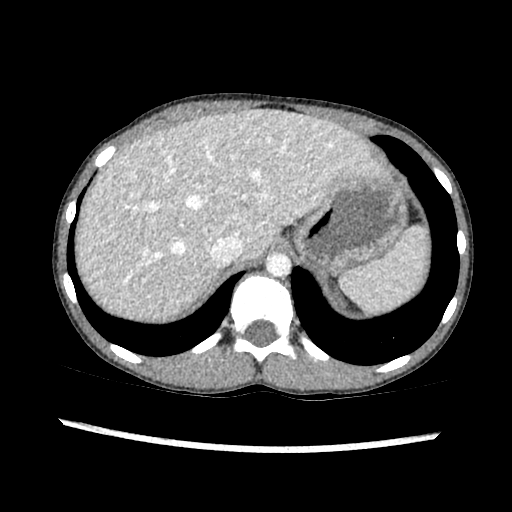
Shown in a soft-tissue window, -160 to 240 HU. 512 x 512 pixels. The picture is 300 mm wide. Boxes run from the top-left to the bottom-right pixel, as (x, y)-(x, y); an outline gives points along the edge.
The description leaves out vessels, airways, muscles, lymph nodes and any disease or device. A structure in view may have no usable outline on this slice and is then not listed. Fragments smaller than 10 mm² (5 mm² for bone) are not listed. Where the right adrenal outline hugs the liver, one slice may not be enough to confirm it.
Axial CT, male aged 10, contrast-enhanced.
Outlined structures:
Right lung: outline (71, 236) (73, 263) (81, 286) (89, 299) (108, 316) (147, 326) (173, 324) (197, 312) (227, 280) (237, 275) (238, 279) (231, 288) (227, 311) (211, 334) (177, 353) (147, 355) (113, 343) (88, 320) (78, 300) (68, 271). Liver at outline (254, 109) (294, 112) (336, 124) (362, 138) (368, 144) (372, 157) (386, 168) (390, 176) (366, 169) (346, 173) (335, 181) (315, 208) (283, 226) (265, 249) (251, 259) (240, 258) (243, 242) (238, 237) (220, 238) (210, 251) (215, 271) (209, 283) (191, 304) (175, 315) (160, 320) (141, 320) (103, 308) (86, 288) (76, 254) (82, 206) (101, 172) (122, 150) (146, 136) (198, 118). Right adrenal gland at outline (218, 271) (219, 275) (213, 285) (209, 291) (204, 296) (201, 297). Spinal canal at (246, 320)-(276, 345). Left lung: outline (378, 136) (396, 138) (408, 146) (449, 195) (457, 228) (455, 245) (459, 268) (455, 290) (433, 332) (408, 353) (381, 363) (363, 365) (334, 357) (311, 339) (294, 304) (292, 272) (296, 267) (307, 272) (328, 307) (338, 316) (354, 322) (391, 314) (422, 293) (432, 269) (430, 222) (408, 176) (373, 140). Stomach: outline (353, 172) (372, 172) (393, 181) (404, 197) (406, 220) (398, 235) (384, 249) (334, 272) (304, 255) (295, 243) (294, 233) (322, 206) (337, 182). The left adrenal gland is at outline (332, 280) (341, 292) (347, 305) (343, 306) (335, 295) (334, 286) (331, 281). Spleen: outline (417, 224) (425, 228) (428, 240) (428, 262) (423, 282) (413, 295) (398, 305) (374, 315) (367, 313) (341, 288) (338, 281) (340, 275) (348, 269) (381, 258) (407, 229). The bones are at (63, 274)-(75, 302); (65, 202)-(75, 222); (95, 146)-(114, 166); (110, 344)-(140, 363); (192, 333)-(220, 354); outline (252, 276) (267, 277) (278, 282) (287, 290) (292, 317) (286, 338) (287, 344) (293, 350) (294, 358) (288, 354) (270, 352) (260, 361) (248, 351) (235, 350) (234, 346) (238, 339) (244, 339) (256, 347) (264, 347) (281, 336) (276, 325) (268, 319) (254, 319) (242, 331) (237, 330) (234, 325) (231, 311) (234, 294) (239, 285); (302, 338)-(328, 360); (377, 356)-(409, 372); (434, 168)-(451, 193); (442, 298)-(456, 322); (457, 231)-(466, 253). Skin surface at outline (222, 92) (309, 98) (361, 108) (410, 131) (447, 166) (469, 219) (471, 272) (456, 323) (439, 348) (413, 371) (382, 387) (345, 395) (294, 395) (260, 386) (212, 395) (193, 395) (167, 391) (133, 377) (102, 358) (84, 340) (64, 306) (54, 274) (58, 213) (74, 176) (101, 141) (152, 108) (187, 96).